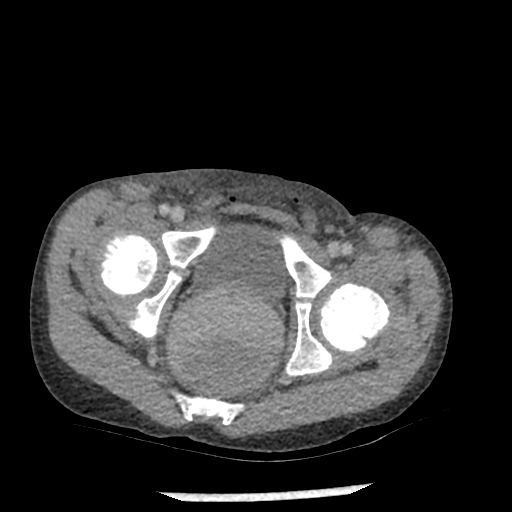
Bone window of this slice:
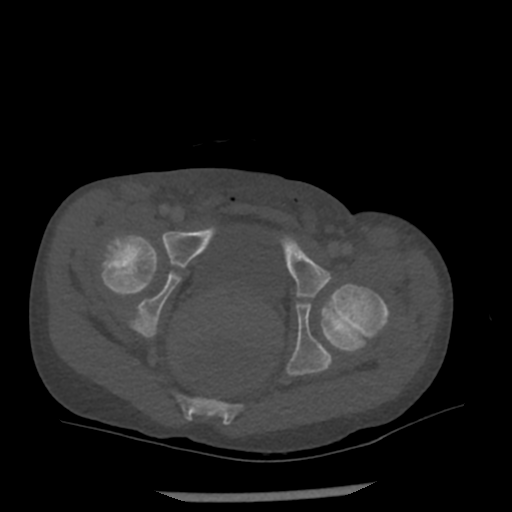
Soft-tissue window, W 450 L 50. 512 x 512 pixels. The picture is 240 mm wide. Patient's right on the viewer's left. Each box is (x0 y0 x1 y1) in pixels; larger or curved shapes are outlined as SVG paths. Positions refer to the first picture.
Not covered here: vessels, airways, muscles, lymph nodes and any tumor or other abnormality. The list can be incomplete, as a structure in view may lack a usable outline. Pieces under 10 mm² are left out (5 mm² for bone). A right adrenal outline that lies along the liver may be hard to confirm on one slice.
Transverse CT slice, boy aged 5, IV contrast given.
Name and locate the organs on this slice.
- Urinary bladder: outline M232 224H251L274 233L286 280L285 288L279 297L271 298L239 285L198 283L195 280L198 264L211 240L219 229Z
- Rectum: outline M217 287L238 288L261 297L275 310L284 330V348L277 366L260 387L243 395L214 396L189 389L174 376L166 356L168 329L178 308L193 296Z
- Right femoral head: outline M129 235L140 236L152 246L156 256V268L152 278L142 289L132 293H119L112 290L104 281L102 264L106 259L105 254L109 250L107 244L115 237Z
- Left femoral head: outline M344 284H357L370 289L382 299L387 308V320L384 326L375 334L365 336L363 338L366 342L365 345L356 350L342 349L333 344L325 336L321 326L323 307L332 294Z
- Other bones: outline M171 271L178 275L181 279L170 292L160 310L155 333L150 337H146L132 328L130 322L134 320L137 316L138 304L145 298H152L158 294L166 282L167 275Z; (162 227 214 268); outline M177 395H181L187 398L215 399L233 405L241 404L242 407L237 411L228 424L223 423V418L216 413L209 416L205 413H193L191 415L192 418L188 420L185 417V413L177 401Z; outline M286 237L294 240L303 252L316 264L327 271L331 277L313 297H298L296 295V281L286 266L284 249L281 241Z; outline M307 302L311 304L308 317L310 334L331 355V362L326 369L321 371L290 375L286 368L295 349L297 340L298 315L296 303Z
- Outer skin contour: outline M195 168L258 172L302 182L325 192L352 210L399 218L430 241L449 277L451 322L439 368L428 386L404 412L386 423L324 446L288 453L259 454L186 439L155 437L102 423L73 412L50 392L38 371L32 351L30 292L40 245L52 217L68 197L88 184L125 175Z